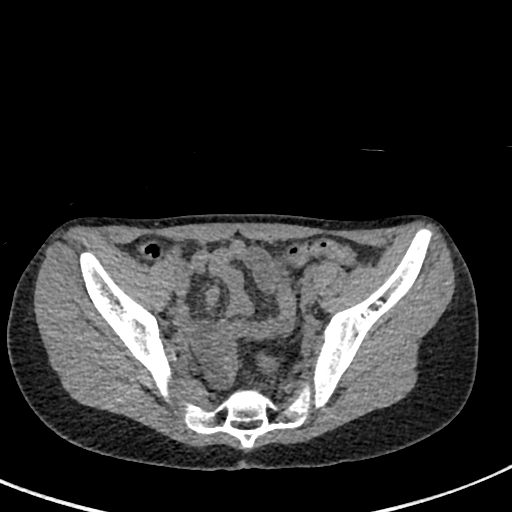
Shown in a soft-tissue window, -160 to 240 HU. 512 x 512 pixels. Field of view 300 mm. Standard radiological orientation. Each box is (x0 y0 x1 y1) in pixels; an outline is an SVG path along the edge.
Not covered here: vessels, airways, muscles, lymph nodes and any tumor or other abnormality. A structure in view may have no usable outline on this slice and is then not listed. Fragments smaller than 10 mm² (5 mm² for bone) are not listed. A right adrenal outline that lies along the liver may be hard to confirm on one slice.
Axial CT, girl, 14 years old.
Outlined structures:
Small intestine: outline M234 239L243 240L247 247L262 248L272 257L279 255L289 273L296 321L294 329L281 337L267 340L239 338L236 341V376L227 390H217L211 388L202 375L179 313L185 305L192 322L202 316L205 313V291L215 283L221 292L213 317L216 319L224 314L228 306L226 284L216 276L197 273L191 256L200 248L210 253L221 247L228 248Z with a hole M233 259H242L258 286L278 298L280 314L277 318L247 321L255 308L244 288L243 272L230 264Z
Large intestine: (138 241 183 261); (255 350 280 377); (281 237 359 268)
Bones: outline M86 252L99 262L111 280L127 296L155 318L169 367L166 395L162 394L152 373L130 351L94 305L80 264V257Z; outline M306 389L309 393V403L303 421L294 427L268 430L258 435L249 447L244 446L237 437L225 431L198 432L189 427L185 419L189 405L196 406L206 413L213 412L231 396L243 391H253L266 398L281 414L286 412Z with a hole M256 418H260L263 423L254 430H239L229 424L233 419Z; outline M423 229L429 231L430 236L416 278L408 290L370 326L327 400L317 406L314 377L325 341V331L331 319L338 312L361 303L381 287L400 264L415 235Z
Skin surface: outline M252 213L329 220H372L412 214L426 216L440 224L467 266L479 321L475 378L459 412L433 434L388 455L328 467L267 471H189L122 461L87 451L51 430L24 398L12 371L6 343L8 317L16 286L45 240L61 225L77 218H167L191 214Z